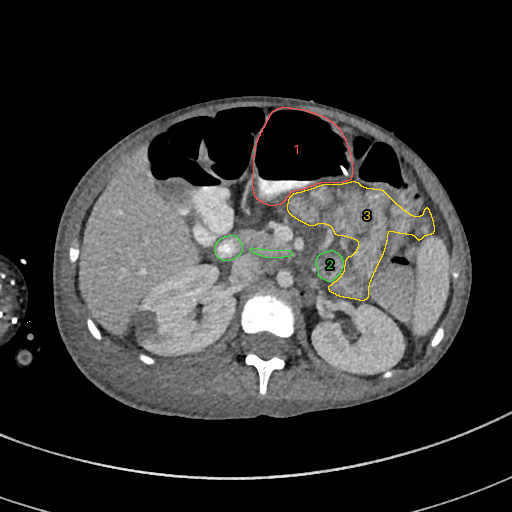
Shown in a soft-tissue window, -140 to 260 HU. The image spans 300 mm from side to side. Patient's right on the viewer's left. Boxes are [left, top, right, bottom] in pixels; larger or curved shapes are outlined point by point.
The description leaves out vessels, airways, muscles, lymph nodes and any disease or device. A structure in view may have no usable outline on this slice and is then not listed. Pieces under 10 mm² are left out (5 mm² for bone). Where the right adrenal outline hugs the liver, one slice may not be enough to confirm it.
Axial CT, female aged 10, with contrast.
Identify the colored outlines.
1: stomach
2: duodenum
3: small intestine
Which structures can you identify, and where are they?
| Label | Position |
|---|---|
| Liver | outline 144,144 145,161 155,190 182,222 201,256 152,286 138,302 129,326 120,335 102,326 83,297 79,283 81,249 86,224 98,200 |
| Right kidney | outline 198,264 216,266 218,276 187,316 191,320 200,320 216,298 231,296 235,300 235,309 227,327 211,345 197,351 179,355 160,355 148,351 139,344 135,335 135,319 140,303 156,286 |
| Large intestine | outline 248,105 261,107 265,118 254,139 247,170 231,190 233,229 220,235 211,247 202,248 196,244 174,208 184,209 191,203 193,187 180,177 159,179 152,175 148,162 149,142 157,132 178,121; outline 351,130 384,140 395,150 417,180 424,200 420,213 413,214 408,211 384,188 367,186 359,180 355,171 355,161 349,139; outline 390,234 411,236 415,240 410,329 370,295 370,286 385,256 |
| Gallbladder | outline 170,178 179,178 186,181 190,185 190,198 189,203 186,206 182,207 172,204 166,200 159,192 158,184 |
| Duodenum | outline 229,235 235,235 239,239 242,245 242,251 237,257 233,259 222,260 216,256 214,247 216,242 220,238; outline 251,247 267,250 289,250 292,252 292,255 283,257 265,257 251,251 249,249; outline 329,250 337,252 343,260 343,267 340,273 331,281 327,281 317,275 318,268 315,264 317,256 |
| Pancreas | outline 240,229 251,229 265,232 270,234 276,240 289,244 291,246 291,249 272,249 251,245 246,248 242,240 234,233 235,231 |
| Spinal canal | outline 260,332 267,332 278,338 280,348 274,356 264,358 259,356 254,351 252,343 255,336 |
| Stomach | outline 281,107 313,112 332,121 340,129 351,155 351,179 321,182 294,190 276,205 256,199 252,187 254,148 269,115 |
| Small intestine | outline 351,181 383,190 414,216 421,215 427,207 434,225 433,233 419,240 411,234 388,232 383,254 369,283 368,297 364,300 339,296 328,289 343,272 345,260 356,250 358,242 335,234 327,224 308,225 287,210 288,199 293,193 322,184 |
| Left kidney | outline 361,304 370,304 387,314 400,328 404,337 405,350 401,360 381,373 357,375 342,371 323,359 312,344 312,330 319,323 336,322 350,344 364,336 368,331 354,316 |
| Spleen | outline 431,236 439,236 448,252 448,292 443,311 433,328 426,335 416,336 412,332 416,260 420,244 425,238 |
| Skeleton | [70, 249, 77, 259]; [88, 322, 99, 337]; [142, 356, 151, 363]; outline 256,296 270,296 289,308 293,318 292,331 289,335 282,337 268,330 251,333 247,332 243,328 242,313 244,307 249,300; outline 250,354 264,361 270,360 272,358 278,358 283,362 283,366 281,368 274,369 270,373 265,386 265,390 263,392 260,390 260,376 258,370 255,366 249,364 246,361 247,356; [384, 372, 391, 377]; [432, 330, 443, 344]; [453, 272, 458, 277] |
| Outer skin contour | [1, 256, 27, 343]; [18, 347, 31, 362]; outline 266,97 320,104 355,114 387,131 432,170 457,212 469,247 471,286 461,325 446,351 420,378 392,395 354,407 286,418 219,420 155,415 128,407 104,393 84,375 70,356 58,330 52,266 58,226 66,203 90,167 113,145 138,128 207,102 |